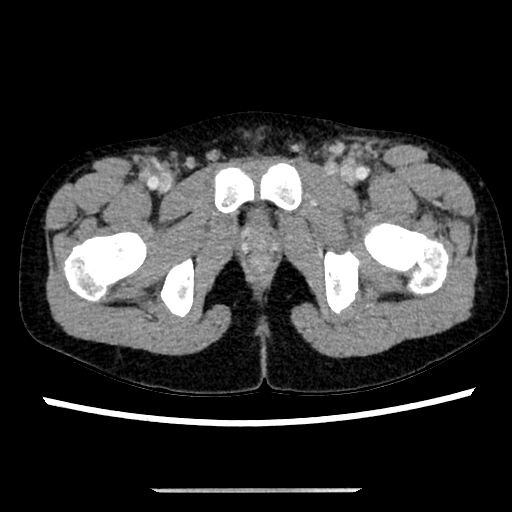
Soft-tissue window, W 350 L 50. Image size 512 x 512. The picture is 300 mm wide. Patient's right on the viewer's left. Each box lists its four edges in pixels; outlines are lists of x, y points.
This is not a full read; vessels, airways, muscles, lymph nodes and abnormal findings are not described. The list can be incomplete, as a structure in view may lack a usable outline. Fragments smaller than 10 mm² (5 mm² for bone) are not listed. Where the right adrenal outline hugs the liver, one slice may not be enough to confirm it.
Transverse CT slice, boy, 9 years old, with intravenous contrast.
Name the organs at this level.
Urinary bladder, rectum, prostate, right proximal femur and left proximal femur.
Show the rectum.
At left=246, top=252, right=273, bottom=276.
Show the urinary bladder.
At left=246, top=206, right=269, bottom=228.
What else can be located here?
Prostate: left=246, top=230, right=272, bottom=251
Right proximal femur: outline (122, 232) (133, 232) (144, 241) (146, 255) (142, 264) (133, 272) (111, 282) (101, 300) (93, 301) (82, 297) (73, 290) (66, 277) (65, 263) (68, 256) (75, 246) (90, 238)
Left proximal femur: outline (383, 223) (422, 234) (443, 245) (448, 256) (448, 266) (443, 284) (437, 290) (426, 294) (414, 294) (407, 288) (412, 274) (421, 266) (419, 263) (417, 262) (408, 269) (400, 270) (378, 262) (369, 254) (365, 246) (365, 235) (371, 228)
Other bones: left=161, top=260, right=193, bottom=316; left=215, top=168, right=253, bottom=212; left=260, top=163, right=301, bottom=209; left=324, top=252, right=358, bottom=313
Outer skin contour: outline (245, 111) (295, 114) (362, 128) (405, 132) (438, 142) (460, 155) (480, 176) (495, 203) (510, 258) (510, 298) (495, 327) (467, 349) (411, 377) (339, 395) (303, 395) (268, 387) (224, 397) (178, 395) (118, 381) (38, 343) (27, 330) (20, 313) (18, 273) (28, 214) (51, 175) (70, 159) (100, 146) (147, 138) (207, 118)